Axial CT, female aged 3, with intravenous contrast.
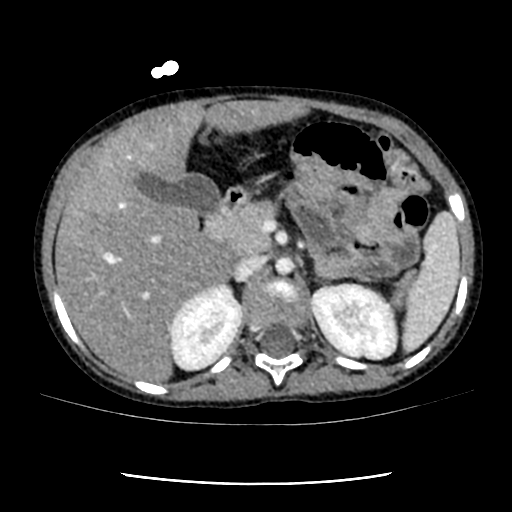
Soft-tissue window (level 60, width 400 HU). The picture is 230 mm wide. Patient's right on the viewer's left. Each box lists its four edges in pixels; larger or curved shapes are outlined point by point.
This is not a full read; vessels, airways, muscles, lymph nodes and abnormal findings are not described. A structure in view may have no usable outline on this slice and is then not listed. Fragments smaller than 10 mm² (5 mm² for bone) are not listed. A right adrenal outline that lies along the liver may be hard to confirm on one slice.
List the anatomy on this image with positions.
The spinal canal is at left=262, top=325, right=295, bottom=358. The liver is at outline (236, 100) (287, 102) (308, 105) (313, 109) (299, 119) (244, 133) (225, 132) (203, 125) (189, 141) (182, 174) (168, 181) (146, 167) (133, 173) (132, 182) (140, 195) (159, 206) (193, 212) (201, 234) (236, 258) (227, 281) (200, 289) (171, 316) (171, 377) (164, 382) (148, 382) (126, 376) (109, 367) (85, 342) (60, 292) (55, 252) (67, 198) (94, 152) (122, 128) (156, 114). Gallbladder at outline (139, 170) (151, 171) (170, 183) (188, 173) (195, 172) (206, 176) (215, 184) (219, 191) (220, 199) (217, 210) (210, 214) (203, 214) (194, 209) (165, 205) (153, 201) (141, 193) (135, 185) (134, 177). Spleen at outline (441, 211) (451, 214) (457, 234) (459, 269) (455, 292) (445, 316) (434, 331) (418, 347) (405, 354) (402, 350) (402, 323) (406, 313) (406, 297) (418, 277) (424, 259) (422, 243) (426, 231). The pancreas is at left=224, top=203, right=275, bottom=254. The duodenum is at outline (233, 186) (243, 187) (248, 193) (247, 200) (225, 224) (222, 233) (223, 241) (215, 241) (208, 238) (204, 234) (204, 223) (208, 217) (215, 214) (220, 209) (227, 191); left=311, top=253, right=348, bottom=278. Small intestine: outline (322, 119) (349, 122) (366, 131) (381, 152) (391, 186) (400, 192) (421, 194) (429, 203) (429, 220) (418, 236) (419, 260) (393, 278) (358, 280) (350, 276) (350, 268) (345, 262) (318, 250) (309, 251) (304, 233) (282, 200) (282, 175) (293, 166) (288, 156) (290, 143) (302, 128). Large intestine at left=196, top=128, right=240, bottom=147; outline (377, 131) (384, 131) (387, 133) (400, 148) (411, 155) (419, 171) (431, 184) (431, 190) (428, 193) (420, 191) (405, 191) (393, 185) (388, 175) (382, 149) (372, 135) (373, 132); outline (410, 267) (415, 267) (417, 269) (417, 273) (405, 295) (403, 306) (401, 308) (397, 308) (392, 304) (390, 295) (397, 280). The left adrenal gland is at left=312, top=277, right=324, bottom=285. The right kidney is at outline (222, 284) (232, 286) (232, 295) (241, 309) (241, 321) (237, 331) (221, 356) (212, 364) (197, 371) (182, 369) (177, 366) (172, 356) (172, 320) (191, 297) (206, 288). Left kidney: outline (338, 283) (368, 286) (390, 304) (398, 328) (397, 347) (390, 356) (381, 360) (347, 357) (324, 337) (312, 311) (311, 297) (316, 290). Bones at outline (54, 294) (57, 294) (59, 296) (64, 305) (66, 313) (78, 340) (76, 342) (69, 336) (60, 321) (54, 303); left=136, top=381, right=165, bottom=394; left=211, top=357, right=230, bottom=372; outline (260, 353) (264, 353) (274, 359) (281, 359) (290, 354) (297, 354) (301, 358) (302, 362) (299, 365) (288, 369) (284, 373) (281, 381) (277, 384) (273, 376) (266, 369) (256, 364) (256, 356); left=269, top=283, right=293, bottom=296; left=336, top=357, right=365, bottom=369; left=405, top=347, right=429, bottom=367; left=449, top=194, right=464, bottom=220; left=456, top=277, right=467, bottom=313. Skin surface at outline (244, 85) (331, 90) (389, 105) (411, 119) (433, 140) (465, 183) (477, 213) (482, 243) (482, 279) (477, 307) (467, 330) (451, 353) (409, 385) (381, 396) (329, 403) (282, 401) (234, 409) (165, 408) (139, 403) (106, 389) (74, 363) (54, 335) (36, 285) (34, 231) (46, 187) (69, 148) (106, 116) (153, 94) (182, 88).